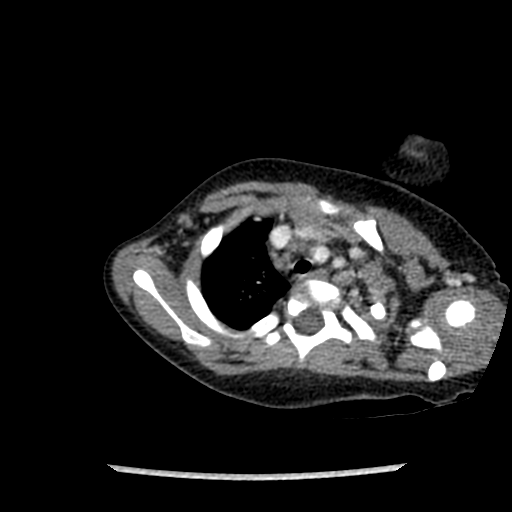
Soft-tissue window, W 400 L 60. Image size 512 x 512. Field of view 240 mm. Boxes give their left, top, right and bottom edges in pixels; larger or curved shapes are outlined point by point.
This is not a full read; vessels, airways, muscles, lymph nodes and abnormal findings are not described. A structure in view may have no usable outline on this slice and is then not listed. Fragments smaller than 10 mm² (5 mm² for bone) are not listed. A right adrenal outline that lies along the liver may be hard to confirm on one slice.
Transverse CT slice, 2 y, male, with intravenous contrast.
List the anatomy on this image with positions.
[{"structure": "vertebral canal", "location": ["left=297, top=310, right=323, bottom=334"]},
{"structure": "right lung", "location": ["outline (249, 220) (270, 222) (261, 240) (273, 269) (288, 287) (274, 300) (266, 314) (248, 327) (239, 329) (221, 319) (211, 309) (204, 295) (202, 272) (206, 261) (222, 241)"], "area": "area 12.7 cm²"},
{"structure": "esophagus", "location": ["left=299, top=269, right=328, bottom=280"]},
{"structure": "bone", "location": ["outline (139, 269) (142, 269) (148, 274) (158, 294) (176, 316) (191, 330) (204, 336) (209, 340) (209, 343) (207, 345) (203, 346) (197, 343) (189, 343) (183, 338) (182, 331) (177, 322) (154, 296) (147, 290) (140, 287) (135, 282) (133, 275)", "outline (189, 282) (191, 282) (201, 294) (209, 312) (220, 330) (214, 329) (207, 325) (198, 317) (193, 310) (189, 301) (187, 291)", "left=201, top=228, right=222, bottom=254", "outline (269, 315) (273, 315) (276, 317) (277, 323) (268, 333) (270, 334) (276, 332) (279, 336) (278, 340) (271, 345) (265, 340) (267, 336) (266, 334) (260, 336) (258, 335) (257, 331) (253, 328) (253, 326) (257, 322)", "outline (324, 311) (330, 311) (334, 314) (339, 325) (351, 334) (351, 339) (349, 342) (345, 342) (338, 338) (328, 338) (315, 345) (301, 358) (297, 348) (283, 327) (285, 324) (288, 323) (291, 325) (296, 335) (312, 336) (321, 330) (325, 325) (323, 314)", "left=288, top=298, right=307, bottom=315", "left=308, top=280, right=338, bottom=301", "left=321, top=201, right=337, bottom=213", "outline (346, 307) (348, 307) (367, 324) (373, 334) (372, 339) (361, 339) (359, 337) (356, 331) (342, 314)", "outline (371, 219) (375, 221) (375, 229) (381, 241) (381, 249) (378, 249) (370, 244) (354, 228) (354, 224) (357, 221) (365, 221)", "left=371, top=303, right=385, bottom=319", "left=410, top=326, right=440, bottom=350", "left=428, top=361, right=445, bottom=380", "left=446, top=300, right=474, bottom=326"]},
{"structure": "body surface (skin)", "location": ["outline (414, 134) (427, 136) (446, 150) (457, 179) (457, 187) (447, 206) (489, 255) (510, 291) (489, 359) (475, 384) (460, 397) (442, 404) (397, 398) (296, 410) (261, 407) (220, 393) (181, 371) (145, 343) (113, 306) (104, 284) (104, 269) (111, 253) (156, 222) (216, 172) (237, 162) (262, 157) (366, 171) (400, 141)"]}]